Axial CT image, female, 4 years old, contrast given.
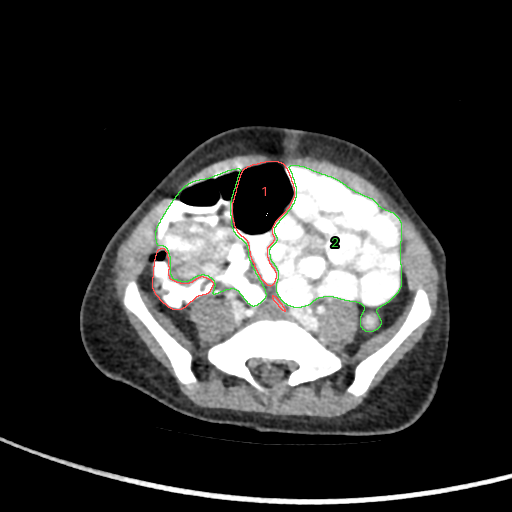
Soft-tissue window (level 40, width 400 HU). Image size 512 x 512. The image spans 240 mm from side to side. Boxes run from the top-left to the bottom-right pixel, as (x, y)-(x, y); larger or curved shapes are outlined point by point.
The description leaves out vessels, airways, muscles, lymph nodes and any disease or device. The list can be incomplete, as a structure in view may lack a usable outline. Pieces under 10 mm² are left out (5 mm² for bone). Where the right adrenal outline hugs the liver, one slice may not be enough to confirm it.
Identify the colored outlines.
1: large intestine
2: small intestine
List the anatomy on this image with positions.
Large intestine: outline (160, 248) (164, 248) (167, 252) (169, 266) (168, 274) (171, 279) (181, 283) (188, 283) (200, 276) (203, 276) (213, 282) (210, 291) (206, 294) (197, 296) (181, 309) (172, 309) (163, 303) (152, 288) (154, 259) (157, 250); outline (265, 161) (283, 163) (294, 187) (294, 197) (286, 211) (275, 222) (272, 228) (274, 240) (267, 248) (269, 262) (276, 272) (275, 281) (270, 286) (258, 274) (250, 256) (248, 243) (237, 232) (232, 218) (232, 202) (242, 170); (272, 295)-(285, 311); 14.4 cm²
Small intestine: outline (236, 168) (240, 171) (230, 203) (231, 224) (246, 243) (251, 264) (266, 293) (265, 298) (254, 306) (233, 288) (213, 294) (215, 284) (207, 275) (198, 275) (188, 281) (173, 279) (168, 251) (157, 245) (155, 239) (160, 219) (185, 185); outline (290, 165) (304, 166) (331, 176) (372, 198) (399, 218) (401, 286) (388, 302) (376, 310) (381, 320) (377, 329) (362, 329) (360, 316) (364, 307) (355, 301) (324, 296) (308, 305) (293, 307) (278, 296) (278, 271) (270, 259) (269, 249) (277, 239) (274, 227) (296, 196); 50.4 cm²
Bones: outline (131, 282) (135, 284) (141, 300) (155, 321) (191, 356) (189, 369) (195, 378) (194, 382) (186, 384) (178, 378) (168, 356) (158, 341) (145, 324) (125, 305) (124, 298) (126, 288); outline (261, 320) (285, 320) (295, 323) (338, 358) (340, 367) (313, 380) (290, 385) (290, 375) (300, 367) (297, 362) (251, 357) (244, 364) (259, 389) (245, 378) (230, 374) (210, 361) (208, 353) (214, 346) (222, 344) (247, 326); outline (419, 289) (425, 292) (428, 299) (430, 308) (428, 318) (415, 328) (392, 352) (380, 366) (362, 394) (357, 396) (348, 391) (354, 382) (356, 368) (359, 364) (383, 347) (399, 331) (412, 308)
Skin surface: outline (250, 125) (324, 132) (365, 150) (390, 173) (438, 240) (447, 271) (448, 347) (435, 394) (424, 413) (410, 426) (375, 436) (316, 437) (258, 433) (209, 423) (179, 413) (110, 378) (88, 355) (80, 330) (82, 301) (115, 232) (166, 174) (194, 148) (224, 131)